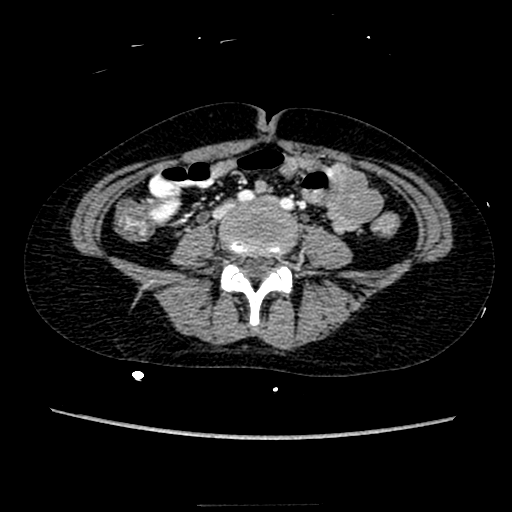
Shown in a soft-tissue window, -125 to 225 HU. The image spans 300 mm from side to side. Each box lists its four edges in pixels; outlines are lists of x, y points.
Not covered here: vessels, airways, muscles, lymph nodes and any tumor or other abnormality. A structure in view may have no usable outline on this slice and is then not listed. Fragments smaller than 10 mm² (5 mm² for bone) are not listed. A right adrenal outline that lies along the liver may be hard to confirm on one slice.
Axial CT image, 12 y, female, IV and oral contrast given.
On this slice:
Large intestine at outline (124, 201) (138, 202) (151, 213) (154, 220) (154, 226) (152, 233) (146, 240) (135, 243) (126, 239) (115, 230) (113, 222) (114, 212) (117, 206); outline (386, 210) (391, 210) (397, 216) (398, 228) (395, 234) (391, 237) (381, 238) (373, 232) (371, 224) (379, 214). Small intestine: outline (261, 147) (274, 148) (293, 156) (314, 157) (329, 164) (339, 162) (364, 172) (369, 184) (381, 194) (381, 210) (360, 227) (338, 234) (328, 221) (326, 211) (297, 195) (294, 180) (283, 177) (276, 170) (247, 172) (234, 169) (206, 188) (187, 187) (182, 190) (180, 209) (159, 222) (144, 201) (151, 194) (149, 180) (165, 168) (192, 162) (220, 161). The skeleton is at outline (227, 266) (237, 268) (254, 291) (258, 290) (262, 283) (272, 273) (285, 267) (291, 275) (291, 286) (288, 291) (269, 291) (261, 300) (257, 323) (252, 324) (250, 322) (250, 303) (247, 296) (241, 291) (228, 291) (222, 286) (222, 273). Outer skin contour at outline (218, 102) (250, 104) (270, 113) (288, 108) (318, 108) (351, 116) (394, 136) (444, 172) (477, 205) (493, 245) (493, 282) (485, 307) (475, 322) (452, 345) (428, 361) (396, 371) (353, 377) (309, 377) (233, 366) (168, 367) (133, 363) (99, 355) (57, 333) (34, 308) (24, 281) (26, 239) (44, 201) (77, 170) (141, 130) (175, 114).